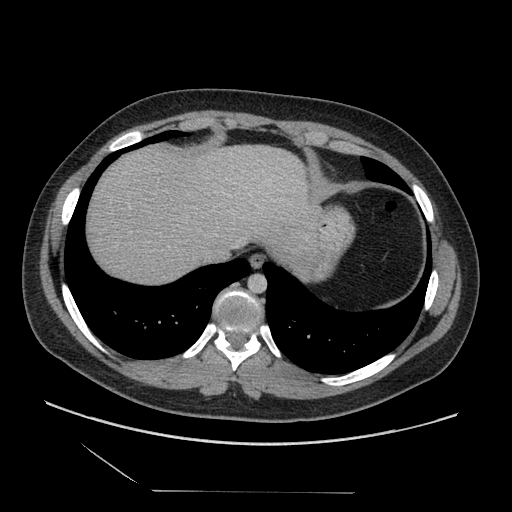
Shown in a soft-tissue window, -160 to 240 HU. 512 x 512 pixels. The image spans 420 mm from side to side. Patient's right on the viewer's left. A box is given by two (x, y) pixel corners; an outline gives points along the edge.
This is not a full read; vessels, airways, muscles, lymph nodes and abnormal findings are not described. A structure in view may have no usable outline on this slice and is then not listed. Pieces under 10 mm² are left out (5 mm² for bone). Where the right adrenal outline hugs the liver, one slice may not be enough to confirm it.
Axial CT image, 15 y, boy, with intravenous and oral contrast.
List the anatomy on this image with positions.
- Spinal canal: outline (236, 330) (243, 332) (247, 336) (246, 342) (240, 346) (232, 345) (227, 339) (228, 335)
- Right lung: outline (114, 153) (118, 155) (101, 172) (91, 190) (83, 222) (89, 255) (104, 274) (128, 284) (153, 288) (171, 284) (212, 264) (225, 264) (242, 258) (249, 265) (246, 275) (217, 292) (199, 336) (186, 349) (167, 357) (139, 359) (105, 343) (86, 322) (66, 280) (66, 236) (82, 189) (100, 163); outline (170, 131) (175, 131) (179, 134) (173, 137) (162, 139) (160, 141) (147, 142) (145, 144) (140, 145) (143, 141) (147, 139) (158, 134) (161, 134) (163, 132); 82.5 cm²
- Left lung: outline (428, 261) (430, 271) (419, 314) (411, 330) (380, 357) (350, 371) (321, 373) (301, 367) (276, 344) (266, 316) (268, 280) (263, 267) (266, 263) (285, 271) (326, 306) (356, 314) (387, 310) (405, 300) (420, 283); outline (363, 158) (370, 158) (372, 160) (376, 160) (384, 164) (404, 182) (407, 189) (404, 190) (391, 183) (385, 183) (383, 181) (375, 181) (371, 179) (364, 170) (364, 166) (362, 164); 68.9 cm²
- Esophagus: outline (255, 253) (263, 253) (264, 255) (263, 262) (258, 268) (252, 267) (249, 262) (249, 257); 1.4 cm²
- Liver: outline (238, 145) (276, 147) (294, 155) (302, 163) (318, 232) (315, 262) (309, 276) (298, 275) (269, 248) (253, 242) (236, 246) (222, 261) (199, 265) (158, 284) (122, 279) (99, 266) (87, 239) (87, 217) (96, 185) (115, 161) (147, 146) (198, 155); 171.7 cm²
- Stomach: outline (334, 202) (341, 203) (348, 210) (353, 220) (354, 231) (350, 241) (337, 258) (331, 274) (324, 279) (315, 280) (314, 276) (318, 267) (321, 247) (320, 221) (324, 210); 12.9 cm²
- Large intestine: outline (390, 199) (395, 200) (398, 203) (398, 205) (393, 212) (386, 213) (383, 210) (383, 203) (386, 200); 1.2 cm²
- Bones: outline (75, 189) (77, 189) (78, 191) (77, 200) (71, 216) (68, 221) (64, 223) (62, 220) (63, 205) (68, 195); outline (63, 286) (65, 286) (69, 291) (89, 333) (102, 348) (98, 347) (91, 341) (74, 321) (64, 300); outline (131, 132) (138, 132) (140, 135) (140, 139) (129, 145) (117, 149) (113, 150) (110, 148) (110, 146) (115, 141); outline (212, 324) (215, 326) (215, 331) (210, 335) (201, 349) (192, 356) (185, 357) (184, 354) (197, 342) (206, 328); outline (219, 331) (223, 333) (225, 340) (229, 344) (226, 348) (227, 350) (233, 352) (245, 351) (245, 344) (250, 340) (253, 335) (255, 335) (259, 343) (259, 347) (254, 353) (243, 359) (237, 365) (236, 368) (233, 369) (232, 362) (230, 359) (217, 347) (215, 343) (215, 340) (219, 335); (225, 291)-(250, 300); outline (229, 308) (236, 309) (242, 315) (243, 323) (240, 327) (234, 327) (228, 321) (226, 317) (226, 311); outline (262, 326) (266, 326) (268, 328) (269, 335) (279, 353) (278, 356) (270, 349) (270, 347) (260, 332) (260, 328); outline (390, 355) (393, 357) (384, 367) (379, 371) (362, 379) (349, 383) (344, 383) (341, 385) (333, 385) (323, 380) (325, 378) (340, 378) (346, 376); outline (414, 186) (418, 187) (429, 200) (433, 215) (431, 220) (427, 219) (424, 214) (416, 198); outline (433, 272) (435, 272) (437, 275) (438, 285) (431, 304) (429, 307) (426, 308) (426, 292) (430, 281) (430, 277)
- Skin surface: outline (191, 88) (253, 90) (347, 104) (389, 120) (425, 149) (463, 211) (479, 264) (479, 290) (471, 324) (459, 350) (440, 373) (394, 399) (359, 413) (312, 423) (263, 425) (193, 419) (147, 409) (93, 383) (42, 346) (28, 321) (22, 295) (26, 232) (42, 189) (61, 162) (114, 113) (155, 94)